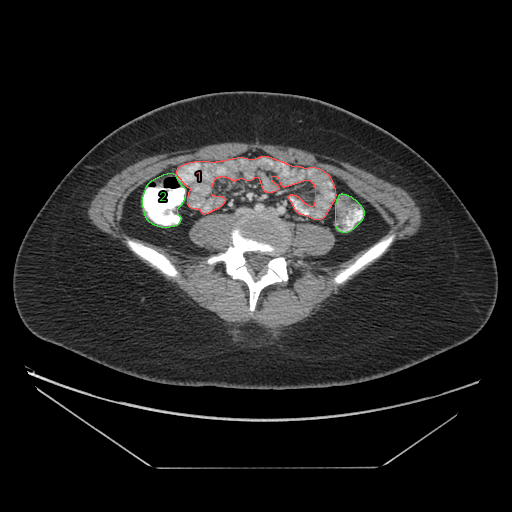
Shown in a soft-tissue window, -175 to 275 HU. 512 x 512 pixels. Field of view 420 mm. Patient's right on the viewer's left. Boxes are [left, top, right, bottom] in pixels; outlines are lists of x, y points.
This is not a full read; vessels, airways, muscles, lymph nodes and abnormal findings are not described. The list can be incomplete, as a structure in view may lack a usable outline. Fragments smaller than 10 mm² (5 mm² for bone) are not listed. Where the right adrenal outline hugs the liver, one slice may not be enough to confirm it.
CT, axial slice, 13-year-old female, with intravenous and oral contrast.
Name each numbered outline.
1: small bowel
2: large bowel
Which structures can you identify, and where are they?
Large bowel: [142, 173, 185, 227]; [335, 193, 364, 232]. Small bowel at outline 260,156 268,156 292,166 319,168 327,173 333,182 336,195 325,216 313,219 300,214 288,198 290,194 296,195 312,206 315,201 315,188 309,180 283,187 276,176 271,179 279,189 272,192 264,191 257,177 235,181 223,176 217,177 212,184 211,193 222,196 224,203 205,214 188,206 187,196 190,189 176,174 179,166 194,161 215,162 237,157 254,159. Bone at outline 129,242 134,242 141,246 151,248 159,254 161,254 175,269 176,273 174,275 169,275 163,272 157,266 138,254 131,247; outline 236,230 242,238 266,245 272,249 270,251 261,251 258,249 246,250 243,252 244,265 254,282 259,281 267,273 268,264 271,260 281,257 286,263 287,279 285,281 282,280 264,286 259,292 252,311 249,308 250,289 248,285 239,278 234,279 227,272 226,263 222,259 212,263 208,262 209,259 225,253 230,247 234,247 232,235; outline 388,238 391,238 391,241 376,257 350,274 343,281 336,281 335,278 338,275 353,265 359,258 374,246 380,242 385,241. Body surface (skin) at outline 238,91 294,94 347,110 398,138 440,174 485,236 497,271 493,308 483,326 470,339 418,365 366,383 323,389 244,391 211,386 173,387 129,377 53,345 25,325 16,307 12,287 16,257 38,212 75,164 111,132 147,112 195,96.